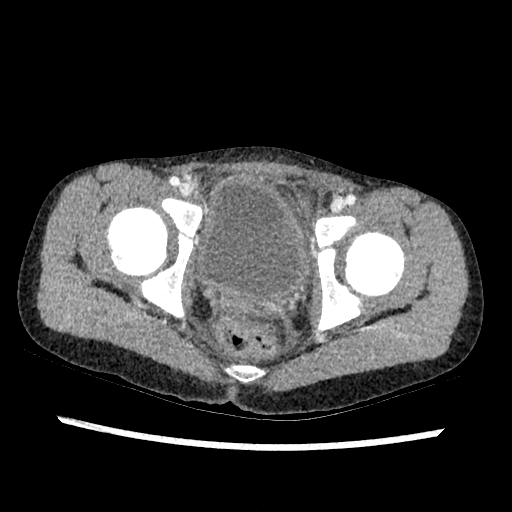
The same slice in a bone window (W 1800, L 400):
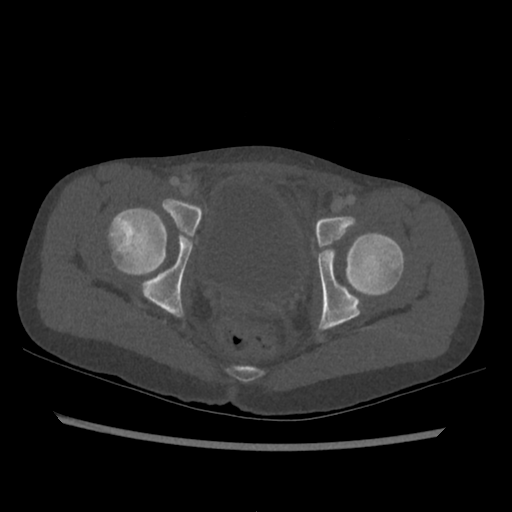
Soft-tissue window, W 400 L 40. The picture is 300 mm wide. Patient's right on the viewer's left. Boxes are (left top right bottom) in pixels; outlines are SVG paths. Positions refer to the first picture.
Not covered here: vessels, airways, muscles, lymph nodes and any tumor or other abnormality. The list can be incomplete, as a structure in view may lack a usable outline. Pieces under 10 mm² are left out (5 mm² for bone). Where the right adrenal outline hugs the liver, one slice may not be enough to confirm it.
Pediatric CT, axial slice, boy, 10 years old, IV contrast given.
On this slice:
The right femoral head is at outline M134 208L154 212L161 220L166 233L163 260L154 269L139 274L127 273L116 266L107 244L108 229L113 219L119 213Z; 11.1 cm². Urinary bladder at outline M237 175L257 177L271 187L288 207L300 229L307 268L301 281L282 295H241L210 285L200 275L198 261L208 230L212 191L223 180Z; 35.4 cm². Rectum at outline M221 316L244 322H256L262 325L275 339L277 345L275 354L270 358H260L253 356H236L227 352L220 344L214 332L215 323Z; 6.8 cm². Left femoral head at outline M368 233L389 237L396 243L402 254V268L399 278L389 290L379 294H368L359 291L350 283L346 275L348 252L351 246L359 237Z; 9.7 cm². The other bones are at outline M167 198L196 205L202 210L198 226L190 238L193 243L182 278L181 304L183 315L180 317L150 301L144 296L141 288L143 281L171 267L177 259L179 251L178 236L181 232L172 217L161 205Z; outline M238 365L253 366L264 372L251 380L242 381L226 370L227 368L231 369L233 366Z; outline M335 216H351L355 219V223L339 239L333 242L335 251L333 271L336 281L359 299L358 308L360 312L347 321L320 330L318 325L321 317L322 290L317 255L322 250L315 235V224L321 218Z. Skin surface at outline M242 146H269L302 152L361 174L405 184L446 205L461 221L471 240L483 293L479 333L464 359L434 379L342 409L297 415H259L231 406L194 403L149 391L111 375L68 363L34 341L20 317L18 278L38 212L62 179L83 168L113 160L176 156Z.